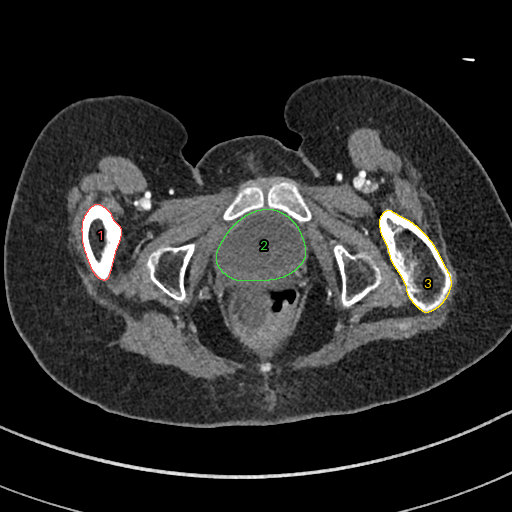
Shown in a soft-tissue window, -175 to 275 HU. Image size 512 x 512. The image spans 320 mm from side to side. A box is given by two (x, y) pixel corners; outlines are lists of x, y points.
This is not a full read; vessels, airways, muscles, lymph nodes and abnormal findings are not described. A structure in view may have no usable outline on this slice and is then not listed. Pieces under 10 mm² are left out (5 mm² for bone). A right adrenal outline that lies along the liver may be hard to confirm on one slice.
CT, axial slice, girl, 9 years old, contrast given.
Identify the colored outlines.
1: right proximal femur
2: urinary bladder
3: left proximal femur
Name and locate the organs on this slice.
| Structure | Location |
|---|---|
| Urinary bladder | outline (261, 209) (277, 210) (296, 224) (304, 241) (305, 257) (294, 271) (283, 277) (269, 280) (233, 279) (218, 267) (217, 249) (238, 220); about 19.7 cm² on this slice |
| Rectum | outline (281, 286) (293, 286) (298, 291) (297, 308) (293, 325) (287, 337) (278, 346) (271, 349) (254, 347) (248, 343) (248, 340) (263, 328) (270, 311) (270, 299) (266, 294) (262, 293) (243, 300) (239, 297) (238, 291) (243, 287); about 8.6 cm² on this slice |
| Right proximal femur | outline (94, 204) (100, 204) (105, 207) (121, 228) (121, 236) (115, 251) (111, 270) (108, 278) (105, 280) (98, 278) (92, 271) (82, 243) (82, 220) (88, 209); about 8.5 cm² on this slice |
| Left proximal femur | outline (386, 210) (391, 210) (416, 225) (432, 242) (449, 273) (451, 280) (449, 292) (443, 302) (431, 311) (424, 312) (412, 302) (401, 276) (390, 259) (379, 227) (380, 216); about 16.3 cm² on this slice |
| Other bones | outline (191, 244) (193, 245) (193, 251) (183, 272) (182, 280) (185, 296) (180, 300) (165, 292) (152, 280) (150, 277) (150, 269) (147, 265) (148, 257) (153, 248) (159, 245) (167, 248) (180, 248); outline (253, 186) (261, 190) (263, 196) (262, 205) (260, 207) (255, 207) (245, 211) (232, 219) (225, 219) (225, 212) (234, 200) (238, 197) (240, 191) (244, 188) (249, 188); outline (282, 183) (290, 184) (295, 187) (297, 193) (309, 211) (309, 219) (300, 221) (283, 209) (269, 205) (268, 194) (270, 190) (274, 186) (278, 186); outline (339, 245) (350, 256) (359, 260) (362, 256) (364, 256) (367, 262) (374, 265) (379, 276) (379, 287) (368, 291) (361, 298) (353, 302) (349, 307) (345, 307) (341, 301) (344, 283) (334, 251) (334, 248) |
| Outer skin contour | outline (344, 74) (381, 78) (418, 96) (449, 124) (487, 173) (511, 218) (510, 335) (450, 380) (410, 399) (351, 415) (316, 417) (267, 427) (178, 427) (129, 419) (91, 405) (57, 383) (37, 362) (18, 333) (1, 280) (1, 242) (14, 192) (28, 154) (47, 123) (68, 105) (85, 98) (132, 96) (174, 116) (185, 131) (185, 153) (196, 160) (216, 145) (244, 136) (263, 135) (286, 144) (292, 143) (295, 138) (284, 116) (291, 95) (312, 80) |